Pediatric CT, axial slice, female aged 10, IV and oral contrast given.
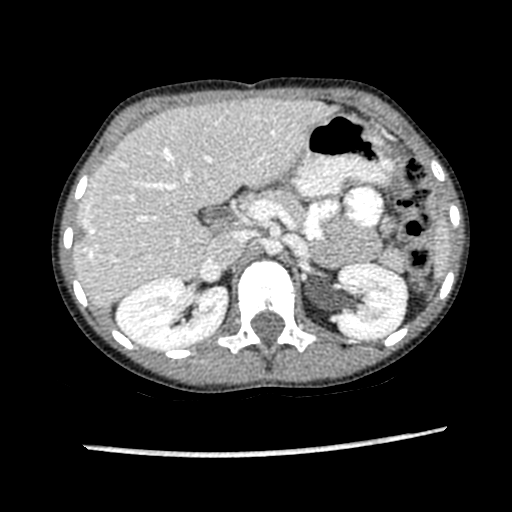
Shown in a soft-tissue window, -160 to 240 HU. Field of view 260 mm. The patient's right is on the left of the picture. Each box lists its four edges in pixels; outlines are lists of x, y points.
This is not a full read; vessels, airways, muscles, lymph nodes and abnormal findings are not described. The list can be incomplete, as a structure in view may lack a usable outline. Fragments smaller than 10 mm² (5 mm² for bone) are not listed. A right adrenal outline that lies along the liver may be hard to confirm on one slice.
On this slice:
Liver: outline (248, 98) (319, 100) (335, 111) (312, 126) (294, 160) (278, 178) (264, 185) (239, 187) (223, 203) (197, 210) (198, 219) (212, 234) (193, 277) (161, 275) (132, 288) (107, 309) (94, 305) (85, 295) (77, 276) (74, 235) (82, 197) (100, 165) (129, 131) (154, 114) (183, 106)
Right kidney: outline (167, 277) (181, 278) (189, 292) (215, 286) (225, 287) (228, 292) (227, 308) (219, 327) (202, 341) (180, 348) (154, 349) (127, 336) (118, 325) (115, 315) (119, 305) (133, 291)
Pancreas: outline (267, 189) (286, 190) (295, 196) (302, 205) (305, 212) (300, 227) (297, 226) (289, 213) (281, 205) (271, 199) (261, 198) (247, 203) (243, 203) (241, 200) (241, 196) (243, 194) (259, 192); left=380, top=246, right=402, bottom=272
Spinal canal: left=253, top=313, right=282, bottom=339
Stomach: outline (338, 114) (363, 120) (383, 136) (395, 156) (394, 179) (381, 186) (347, 182) (336, 193) (302, 198) (290, 179) (312, 130) (322, 121)
Small intestine: outline (359, 186) (370, 186) (381, 194) (391, 224) (389, 237) (379, 252) (370, 259) (333, 268) (325, 267) (311, 255) (306, 240) (306, 206) (314, 200) (333, 197)
Left kidney: outline (362, 262) (391, 270) (404, 280) (407, 287) (407, 304) (403, 319) (392, 332) (376, 340) (349, 337) (329, 318) (345, 308) (354, 309) (360, 303) (356, 297) (338, 285) (337, 277) (344, 266)
Large intestine: outline (388, 140) (403, 142) (410, 148) (424, 164) (433, 182) (432, 266) (426, 277) (426, 285) (420, 290) (414, 289) (407, 279) (405, 260) (398, 245) (398, 219) (392, 198) (403, 183) (403, 164)
Spleen: left=433, top=213, right=451, bottom=282
Bones: left=64, top=228, right=72, bottom=247; left=74, top=281, right=87, bottom=305; left=75, top=177, right=87, bottom=198; left=112, top=331, right=132, bottom=348; left=166, top=349, right=189, bottom=358; outline (264, 261) (278, 264) (287, 273) (292, 286) (292, 311) (295, 324) (303, 332) (315, 338) (301, 351) (290, 343) (278, 341) (285, 327) (285, 321) (277, 312) (270, 309) (271, 303) (267, 300) (264, 301) (265, 307) (250, 320) (251, 328) (259, 339) (256, 343) (245, 345) (234, 353) (228, 347) (218, 343) (220, 338) (234, 336) (240, 330) (238, 284) (249, 266) (255, 262); left=385, top=329, right=406, bottom=345; left=432, top=161, right=443, bottom=180; left=440, top=273, right=453, bottom=297; left=450, top=206, right=459, bottom=225
Skin surface: outline (279, 77) (340, 78) (373, 86) (395, 101) (430, 138) (451, 166) (468, 212) (469, 250) (459, 290) (440, 322) (412, 350) (387, 367) (342, 385) (315, 389) (268, 387) (199, 394) (145, 379) (97, 348) (76, 324) (60, 295) (52, 265) (52, 228) (64, 184) (107, 116) (138, 92) (193, 80) (253, 82)